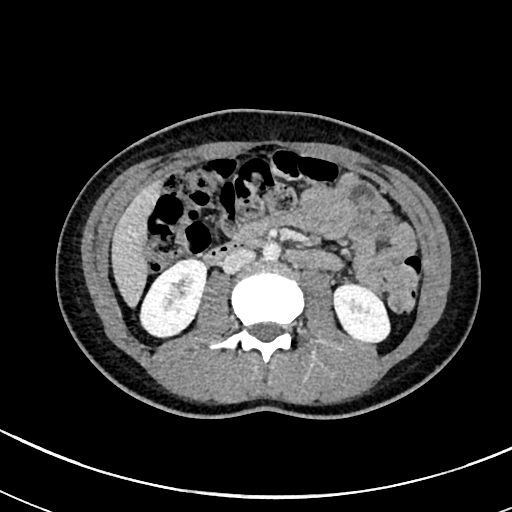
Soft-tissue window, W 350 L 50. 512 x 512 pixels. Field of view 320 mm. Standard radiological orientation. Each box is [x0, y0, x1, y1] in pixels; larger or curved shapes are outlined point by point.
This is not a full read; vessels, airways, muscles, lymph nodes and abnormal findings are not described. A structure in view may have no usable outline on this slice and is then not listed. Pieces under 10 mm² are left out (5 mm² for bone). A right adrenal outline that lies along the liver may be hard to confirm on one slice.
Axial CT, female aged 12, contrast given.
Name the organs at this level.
Vertebral canal, liver, duodenum, small bowel, large bowel, right kidney and left kidney.
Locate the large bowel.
Outline 253,156 265,158 276,179 295,190 297,205 287,213 270,214 250,184 237,176 228,177 220,183 213,200 202,210 214,236 213,244 197,255 177,258 149,275 145,264 146,221 165,176 210,158; outline 412,254 418,254 422,260 421,283 413,308 406,314 399,314 394,312 387,303 380,278 380,269 384,264 400,262.
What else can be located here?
- Vertebral canal: outline 258,322 275,322 280,328 278,335 271,340 258,339 251,333 252,326
- Liver: outline 157,179 160,181 159,187 144,223 144,286 136,305 130,307 120,293 114,277 111,259 112,239 116,224 124,209 143,188
- Duodenum: outline 256,239 265,239 265,243 260,251 250,248 234,249 215,265 211,265 204,260 204,256 208,252 222,244 231,241 245,241
- Small bowel: outline 277,148 336,162 345,172 355,172 373,185 397,215 411,226 416,238 416,251 400,260 386,261 378,269 383,297 356,279 354,244 346,237 323,239 291,225 272,227 254,238 230,239 221,232 217,224 220,211 214,200 221,184 230,178 236,177 249,185 270,216 286,215 299,205 300,191 307,184 300,179 284,179 276,175 269,154; outline 285,248 305,248 328,252 339,257 343,261 343,265 338,270 326,271 290,263 280,256 281,252
- Right kidney: outline 184,259 198,259 207,269 197,311 190,323 179,333 166,338 155,337 148,333 140,323 139,312 142,301 153,282 173,264
- Left kidney: outline 348,283 369,289 383,303 391,330 381,341 363,342 357,340 347,334 340,324 333,305 333,293 338,286
- Bone: outline 243,331 247,332 262,342 271,342 277,337 283,334 287,334 290,339 289,346 285,349 278,347 272,352 267,360 264,360 261,352 257,348 245,349 239,341 233,347 213,346; outline 261,273 277,274 292,280 301,291 302,309 290,322 260,321 246,325 236,315 232,304 234,288 245,278
- Body surface (skin): outline 232,108 307,112 363,128 416,158 445,187 460,208 473,236 480,265 481,287 476,314 466,338 454,355 410,393 377,409 337,419 310,419 271,411 218,419 186,417 149,405 122,390 100,371 73,338 58,303 55,265 64,221 80,191 100,168 134,142 176,122